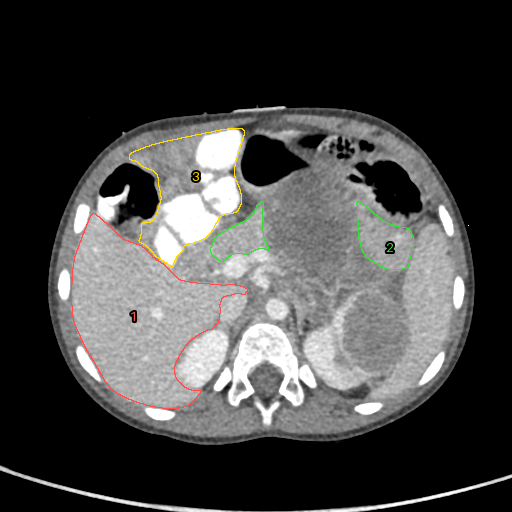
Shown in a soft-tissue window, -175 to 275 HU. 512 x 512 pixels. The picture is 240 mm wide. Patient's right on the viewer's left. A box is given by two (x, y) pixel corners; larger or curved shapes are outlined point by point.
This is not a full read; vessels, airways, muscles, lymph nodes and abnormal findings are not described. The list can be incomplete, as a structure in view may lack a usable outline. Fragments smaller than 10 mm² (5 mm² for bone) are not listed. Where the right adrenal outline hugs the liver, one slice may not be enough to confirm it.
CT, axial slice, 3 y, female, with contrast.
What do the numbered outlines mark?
1: liver
2: pancreas
3: small intestine
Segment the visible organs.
Liver: outline (93, 212) (121, 237) (144, 247) (181, 280) (235, 284) (247, 288) (245, 294) (224, 296) (219, 305) (218, 323) (193, 338) (179, 355) (174, 366) (176, 378) (189, 389) (201, 390) (188, 405) (155, 407) (116, 393) (104, 381) (80, 338) (72, 316) (72, 268) (76, 250); 40.2 cm²
Large intestine: outline (121, 161) (132, 162) (155, 176) (159, 200) (150, 219) (143, 220) (135, 215) (113, 226) (95, 210) (93, 194) (109, 172); (293, 132)-(379, 162); 11.1 cm²
Gallbladder: (118, 217)-(139, 238)
Small intestine: outline (227, 128) (244, 130) (234, 167) (241, 204) (236, 212) (222, 215) (205, 238) (186, 244) (170, 267) (138, 240) (141, 223) (154, 218) (161, 197) (157, 175) (129, 159) (129, 154) (151, 144); 21.3 cm²
Duodenum: outline (231, 214) (236, 216) (236, 221) (219, 231) (212, 238) (208, 247) (209, 255) (214, 260) (221, 263) (220, 271) (228, 278) (228, 281) (221, 283) (190, 280) (179, 277) (174, 270) (175, 264) (178, 258) (185, 251) (186, 247) (198, 244) (207, 239) (220, 219); 3.9 cm²
Right kidney: (175, 329)-(228, 388); 4.7 cm²
Pancreas: outline (260, 201) (263, 202) (263, 236) (269, 250) (259, 248) (246, 254) (234, 253) (223, 261) (216, 259) (210, 252) (210, 247) (214, 238) (226, 229) (248, 218) (254, 212) (256, 205); outline (357, 201) (361, 202) (384, 221) (395, 226) (409, 228) (413, 236) (413, 248) (407, 267) (387, 269) (370, 260) (362, 252) (358, 238); 9.4 cm²
Stomach: outline (253, 132) (280, 136) (307, 156) (323, 162) (348, 164) (368, 157) (393, 158) (417, 180) (427, 198) (427, 208) (417, 221) (409, 225) (392, 223) (360, 200) (343, 180) (322, 168) (296, 171) (266, 197) (253, 199) (243, 189) (236, 174) (242, 144); 16.8 cm²
Spinal canal: (248, 364)-(283, 396)
Left kidney: outline (307, 170) (328, 172) (348, 188) (354, 202) (361, 253) (379, 268) (401, 271) (404, 275) (400, 298) (408, 331) (405, 354) (388, 374) (350, 390) (327, 386) (306, 358) (303, 341) (317, 314) (316, 293) (309, 283) (276, 258) (264, 230) (266, 200) (290, 177); 41.3 cm²
Left adrenal gland: (292, 292)-(309, 330)
Spleen: outline (431, 223) (436, 223) (445, 235) (455, 271) (451, 283) (451, 318) (445, 341) (412, 388) (391, 397) (370, 398) (369, 394) (393, 374) (408, 352) (410, 332) (403, 292) (420, 232); 14.4 cm²
Bones: (58, 270)-(70, 299); (74, 204)-(89, 233); (76, 346)-(100, 380); (145, 407)-(174, 420); outline (256, 323) (268, 323) (278, 327) (289, 340) (292, 353) (297, 360) (297, 367) (299, 369) (306, 364) (312, 373) (314, 387) (297, 378) (303, 394) (298, 405) (294, 405) (279, 392) (284, 374) (279, 366) (267, 359) (263, 359) (250, 369) (247, 379) (253, 392) (242, 398) (236, 405) (230, 403) (228, 398) (233, 384) (231, 379) (221, 389) (214, 389) (224, 369) (227, 367) (231, 372) (233, 370) (242, 336) (250, 326); (256, 402)-(278, 424); (355, 402)-(381, 414); (419, 352)-(444, 384); (439, 206)-(453, 235); (453, 276)-(464, 308)
Skin surface: outline (285, 106) (341, 108) (368, 114) (408, 136) (433, 163) (457, 205) (473, 262) (473, 311) (461, 352) (447, 378) (420, 405) (386, 425) (345, 441) (316, 443) (268, 436) (204, 447) (133, 427) (109, 413) (84, 390) (70, 370) (54, 333) (48, 305) (48, 270) (66, 205) (98, 155) (133, 128) (174, 116) (230, 110) (272, 110)